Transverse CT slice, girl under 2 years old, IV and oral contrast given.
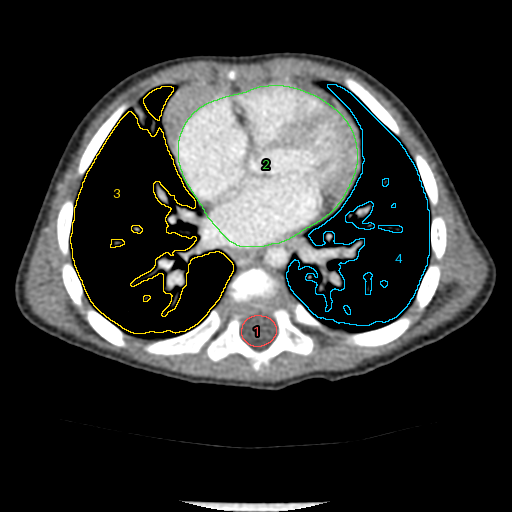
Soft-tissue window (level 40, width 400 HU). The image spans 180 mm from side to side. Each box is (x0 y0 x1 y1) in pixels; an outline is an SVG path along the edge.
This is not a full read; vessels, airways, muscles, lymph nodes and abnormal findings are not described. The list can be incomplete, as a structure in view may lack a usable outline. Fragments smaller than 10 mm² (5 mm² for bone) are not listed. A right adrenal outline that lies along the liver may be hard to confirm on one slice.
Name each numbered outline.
1: spinal canal
2: heart
3: right lung
4: left lung
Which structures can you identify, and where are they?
| Structure | Location |
|---|---|
| Spinal canal | (241 315 276 346) |
| Right lung | outline M128 111L152 136L159 127L161 129L177 173L195 200L194 208L181 205L158 181L153 184L157 199L171 208L165 218L166 231L196 237L189 248L175 250L173 255L166 252L158 257L150 271L130 284L133 286L162 273L163 290L172 295L161 314L164 316L175 307L180 297L192 258L219 251L233 264V271L219 299L197 324L185 331L133 333L122 328L90 301L72 258L70 236L82 182L106 139Z; (143 86 173 120) |
| Left lung | outline M327 84H336L350 92L400 142L417 170L427 199V265L407 306L385 322L356 325L317 317L293 293L286 278L288 266L294 259L298 260L299 269L304 266L313 268L317 277L308 273L305 278L316 282L315 292L324 295L327 311L332 301L330 291L344 287L338 264L355 259L364 244L363 238L349 244L334 243L331 231L323 234L325 243L322 245H315L308 236L341 208L362 172L364 160L362 130L350 110Z with a hole M369 201L373 204L372 209L362 222L372 223V228H359L345 220L350 211Z |
| Heart | outline M268 85L303 90L336 109L353 132L357 164L343 198L321 220L279 243L239 246L229 241L212 223L186 183L178 162V140L185 122L199 107L225 96Z |
| Esophagus | (236 251 258 262) |
| Bones | (57 203 72 253); (63 265 81 304); outline M120 108L123 109L120 115L107 133L87 167L81 172L79 170L80 160L89 143L98 130Z; (89 311 122 345); outline M213 311L217 313L219 318V324L209 338L196 352L163 354L156 353L150 350V347L158 342L177 338L196 329L209 317Z; outline M234 321L238 324V334L240 339L254 354L247 356L239 352H230L220 359L213 360L208 355V348L228 329L229 325Z; (233 269 268 298); outline M279 311H284L288 316L289 322L304 336H307L311 340L313 344L311 351L307 354H303L285 349L274 356H269L265 361L261 360L258 368L256 369L253 365L260 360L258 355L265 352L275 341L279 334L278 322L275 315L276 312Z; (295 305 316 323); outline M349 80L355 82L362 87L391 116L398 128L396 132L385 124L349 87Z; (357 319 408 346); (417 157 437 202); (418 267 439 307); (431 219 446 257) |
| Skin surface | outline M269 52L309 53L348 64L382 84L407 108L437 154L491 258L493 284L480 310L441 339L371 371L274 389L197 383L153 373L72 345L31 322L17 298L19 265L59 161L75 130L93 106L124 80L163 62L198 55Z |